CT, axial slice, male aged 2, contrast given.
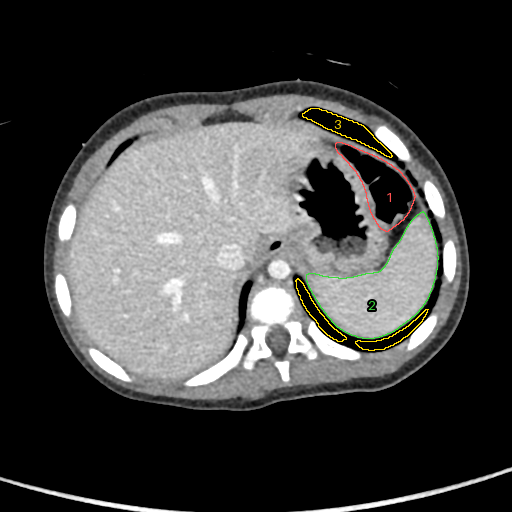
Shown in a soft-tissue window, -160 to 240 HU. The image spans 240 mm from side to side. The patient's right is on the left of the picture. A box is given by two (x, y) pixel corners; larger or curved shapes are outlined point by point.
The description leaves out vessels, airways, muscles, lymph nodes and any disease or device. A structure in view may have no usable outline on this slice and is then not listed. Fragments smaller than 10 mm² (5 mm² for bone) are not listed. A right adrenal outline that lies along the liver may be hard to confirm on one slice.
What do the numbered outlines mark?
1: large bowel
2: spleen
3: left lung
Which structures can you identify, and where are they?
| Label | Position |
|---|---|
| Vertebral canal | (265, 327)-(291, 353) |
| Right lung | (240, 284)-(248, 313) |
| Left lung | outline (297, 278) (303, 283) (319, 311) (335, 329) (346, 337) (346, 339) (342, 341) (337, 341) (327, 335) (318, 326) (316, 321) (306, 310) (300, 299) (300, 296) (296, 288) (295, 280); outline (310, 108) (319, 108) (326, 110) (363, 125) (391, 153) (392, 156) (386, 156) (355, 139) (341, 135) (323, 127) (310, 119) (303, 117) (302, 113); outline (425, 309) (428, 309) (422, 321) (407, 336) (393, 345) (386, 347) (384, 349) (368, 350) (362, 349) (355, 343) (355, 341) (357, 340) (375, 341) (387, 338) (407, 326); area 6.3 cm² |
| Esophagus | (266, 238)-(284, 254) |
| Liver | outline (230, 123) (284, 126) (307, 132) (320, 140) (297, 159) (285, 179) (286, 210) (299, 229) (274, 234) (259, 246) (253, 263) (235, 291) (232, 337) (229, 347) (219, 359) (181, 378) (160, 379) (140, 375) (98, 345) (78, 314) (70, 279) (69, 254) (79, 213) (99, 179) (135, 143) (166, 132); area 92.8 cm² |
| Spleen | outline (422, 211) (431, 226) (438, 256) (435, 279) (423, 306) (397, 329) (379, 337) (357, 337) (337, 327) (312, 294) (306, 274) (345, 278) (379, 271) (410, 221); area 18.5 cm² |
| Stomach | outline (318, 145) (339, 156) (356, 175) (365, 194) (368, 213) (385, 240) (382, 260) (358, 274) (336, 276) (317, 273) (308, 268) (302, 258) (299, 245) (301, 228) (288, 211) (286, 183) (300, 158); area 19.9 cm² |
| Large bowel | outline (336, 142) (351, 145) (391, 164) (402, 173) (413, 189) (415, 197) (409, 212) (403, 220) (388, 231) (381, 229) (373, 218) (362, 182) (356, 172) (337, 152); area 7.4 cm² |
| Bone | (55, 274)-(71, 315); (59, 205)-(75, 240); outline (91, 349) (99, 351) (116, 363) (124, 371) (129, 380) (127, 381) (120, 379) (99, 366) (90, 354) (89, 351); outline (240, 335) (242, 335) (246, 339) (246, 344) (242, 350) (239, 360) (234, 366) (213, 381) (205, 384) (188, 385) (186, 383) (193, 377) (225, 358) (233, 349); outline (271, 287) (280, 288) (291, 297) (293, 304) (284, 322) (294, 321) (301, 325) (301, 334) (310, 344) (310, 348) (315, 352) (316, 356) (311, 359) (305, 352) (289, 352) (290, 332) (284, 325) (284, 322) (275, 322) (268, 325) (264, 336) (265, 344) (271, 352) (270, 355) (254, 360) (249, 369) (244, 366) (244, 363) (254, 344) (251, 331) (256, 326) (265, 326) (267, 324) (252, 315) (251, 306) (255, 296) (259, 292); (275, 361)-(289, 381); outline (311, 322) (313, 322) (315, 326) (327, 338) (337, 344) (353, 350) (359, 356) (355, 359) (343, 359) (324, 353) (308, 332) (308, 328); outline (382, 126) (394, 134) (404, 145) (409, 156) (408, 159) (400, 158) (379, 139) (376, 135) (376, 131) (378, 128); (408, 316)-(436, 349); (424, 181)-(444, 217); (443, 241)-(456, 280) |
| Body surface (skin) | outline (282, 80) (328, 84) (378, 104) (396, 116) (439, 163) (459, 207) (469, 256) (467, 297) (457, 326) (447, 342) (414, 373) (375, 391) (305, 397) (243, 411) (162, 405) (113, 391) (73, 354) (56, 324) (46, 293) (46, 226) (54, 197) (68, 167) (84, 143) (111, 116) (131, 104) (172, 92) (229, 91) |